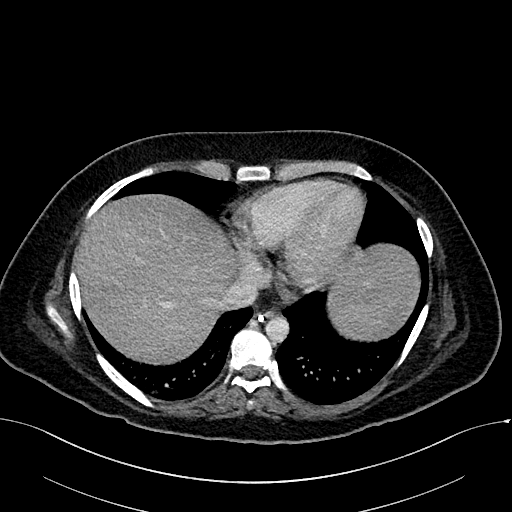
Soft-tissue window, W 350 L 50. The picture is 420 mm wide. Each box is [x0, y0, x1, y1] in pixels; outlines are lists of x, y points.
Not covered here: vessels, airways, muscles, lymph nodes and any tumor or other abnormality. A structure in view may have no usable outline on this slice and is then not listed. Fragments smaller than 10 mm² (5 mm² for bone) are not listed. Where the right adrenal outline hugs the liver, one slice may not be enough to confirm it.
Transverse CT slice, male aged 15, with contrast.
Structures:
- Spinal canal: outline 247,365 254,365 257,367 258,373 255,377 249,378 245,375 244,368
- Right lung: outline 90,326 93,327 97,333 117,353 124,358 119,364 117,359 115,361 111,361 99,349 92,336; outline 163,172 188,172 212,180 231,182 234,184 235,189 229,196 209,209 198,207 181,197 168,193 118,195 131,182; outline 243,308 250,309 251,316 240,329 227,338 229,343 221,368 196,393 180,397 170,391 174,388 168,381 165,381 160,388 154,387 153,383 150,387 146,381 147,376 142,380 139,379 127,369 128,362 140,366 163,368 180,364 203,346 223,314 with a hole 194,368 196,376 193,378 191,371; 42.6 cm²
- Left lung: outline 365,182 380,186 415,223 427,258 427,294 400,352 381,377 356,395 350,392 351,397 347,399 337,403 316,403 298,394 278,367 276,353 292,330 284,311 309,295 322,295 325,319 338,337 356,344 376,344 392,337 406,324 422,289 420,264 409,249 391,241 374,241 366,245 359,242 358,235 368,203; 74.2 cm²
- Heart: outline 328,175 353,182 365,194 357,235 342,266 327,284 289,305 275,290 259,289 242,277 236,251 221,225 220,214 229,204 264,184; 88.9 cm²
- Esophagus: outline 262,311 269,311 273,315 265,323 259,323 255,319 256,314; 1.3 cm²
- Liver: outline 148,194 178,198 216,222 233,250 237,266 237,274 222,292 219,310 205,338 187,356 165,364 133,359 102,335 84,306 75,267 82,236 92,218 112,202; outline 377,243 401,247 415,260 419,273 419,288 409,315 363,301 329,310 328,294 350,260 360,251; 171.2 cm²
- Spleen: outline 359,303 382,306 407,319 396,331 380,339 351,339 343,335 333,325 328,314 337,308; 14.4 cm²
- Bones: outline 49,308 53,308 59,315 65,326 64,330 52,319 48,313; outline 72,274 75,276 77,280 80,293 79,317 76,315 74,311 72,301 70,298 69,281 70,276; outline 145,170 151,170 151,172 137,177 126,183 109,197 93,213 89,216 88,215 91,207 96,200 107,189 115,183 135,174 138,174 140,172 143,172; outline 99,355 121,376 138,389 150,403 150,405 146,405 138,401 115,383 101,366 98,360; outline 243,330 256,331 264,336 268,341 271,349 268,359 276,363 277,375 282,387 279,387 272,378 271,374 273,372 267,368 265,369 262,365 247,363 237,369 230,364 232,359 232,345 234,338; outline 265,376 267,376 270,380 269,385 259,385 250,392 247,391 243,386 232,383 232,380 236,377 251,382 261,380; outline 243,168 266,168 269,172 269,176 266,178 241,179 238,174 239,170; [355, 167, 370, 179]; outline 425,306 427,306 427,314 423,325 405,357 401,362 399,362 402,357 402,353 408,338; outline 418,219 420,219 429,230 432,240 430,255 428,255 424,242 420,235 417,223
- Skin surface: outline 265,130 334,130 370,138 402,152 439,183 469,231 487,267 499,303 499,346 489,368 478,381 408,417 374,425 344,437 311,443 263,445 206,441 140,429 95,413 1,360 1,275 42,211 75,174 103,154 149,136 172,132